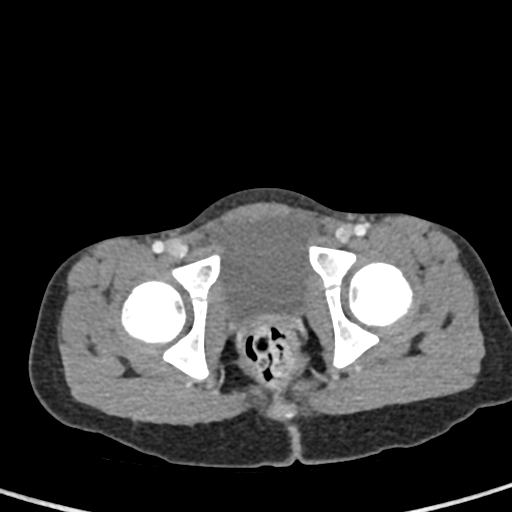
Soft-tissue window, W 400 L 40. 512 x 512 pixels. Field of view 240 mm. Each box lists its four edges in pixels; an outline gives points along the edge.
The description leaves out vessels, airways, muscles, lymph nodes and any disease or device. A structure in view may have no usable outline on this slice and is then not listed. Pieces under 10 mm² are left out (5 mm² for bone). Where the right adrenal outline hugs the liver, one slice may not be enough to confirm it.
Transverse CT slice, girl aged 6, contrast given.
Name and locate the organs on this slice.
[{"structure": "right femoral head", "location": ["outline (149, 281) (161, 281) (169, 284) (177, 291) (183, 302) (184, 323) (178, 333) (164, 343) (147, 343) (132, 337) (125, 330) (121, 320) (122, 307) (130, 292) (137, 285)"]},
{"structure": "urinary bladder", "location": ["outline (272, 217) (309, 219) (316, 226) (307, 243) (302, 310) (298, 314) (266, 312) (234, 320) (226, 302) (222, 254) (212, 240) (212, 234) (221, 224)"]},
{"structure": "rectum", "location": ["outline (260, 323) (276, 323) (285, 327) (292, 333) (297, 342) (298, 362) (295, 372) (285, 384) (274, 389) (264, 386) (252, 375) (242, 361) (239, 352) (242, 335) (250, 327)"]},
{"structure": "left femoral head", "location": ["outline (372, 263) (386, 263) (400, 271) (407, 280) (412, 296) (408, 310) (401, 317) (381, 326) (374, 326) (356, 316) (349, 304) (352, 278) (361, 268)"]},
{"structure": "other bones", "location": ["outline (213, 255) (219, 257) (219, 272) (215, 281) (208, 288) (205, 298) (207, 303) (203, 347) (208, 374) (204, 378) (198, 379) (163, 358) (164, 352) (186, 336) (194, 323) (193, 299) (172, 272) (177, 268)", "outline (312, 246) (341, 250) (355, 256) (355, 261) (342, 276) (339, 284) (341, 310) (350, 322) (378, 338) (376, 343) (352, 362) (339, 368) (334, 365) (335, 335) (326, 296) (326, 290) (335, 286) (333, 284) (326, 287) (322, 277) (313, 268) (309, 257) (309, 249)"]},
{"structure": "outer skin contour", "location": ["outline (253, 188) (290, 190) (345, 211) (409, 214) (441, 224) (465, 239) (481, 259) (503, 307) (510, 314) (510, 403) (483, 409) (438, 437) (412, 447) (339, 464) (290, 465) (251, 471) (169, 463) (107, 437) (71, 427) (53, 417) (32, 388) (29, 352) (44, 292) (59, 266) (86, 246) (113, 237) (179, 226) (221, 198)"]}]